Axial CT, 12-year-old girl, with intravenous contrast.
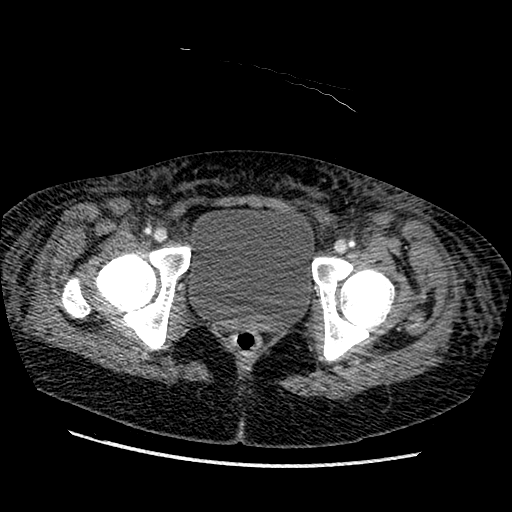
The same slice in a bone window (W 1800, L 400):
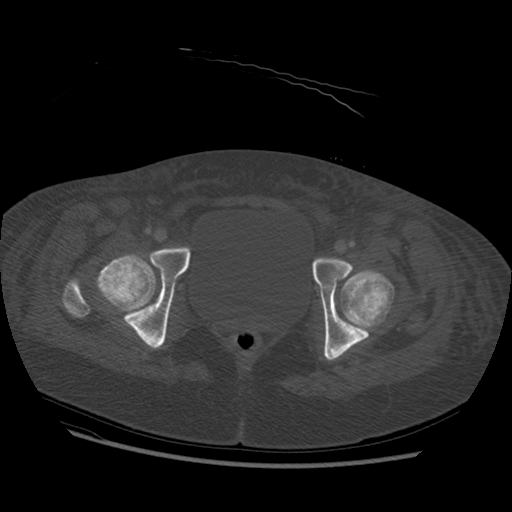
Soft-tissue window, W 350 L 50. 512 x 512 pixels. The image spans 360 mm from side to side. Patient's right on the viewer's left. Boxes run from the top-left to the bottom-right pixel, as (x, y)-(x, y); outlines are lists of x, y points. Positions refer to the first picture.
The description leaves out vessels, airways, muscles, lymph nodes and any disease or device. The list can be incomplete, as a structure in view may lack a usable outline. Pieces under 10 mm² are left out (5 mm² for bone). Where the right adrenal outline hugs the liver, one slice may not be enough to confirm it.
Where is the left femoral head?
Outline (365, 269) (379, 272) (390, 280) (394, 287) (394, 300) (389, 314) (381, 324) (374, 327) (364, 327) (349, 321) (343, 315) (340, 307) (340, 289) (342, 284) (351, 275).
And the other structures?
- Urinary bladder: outline (221, 210) (289, 212) (302, 216) (309, 223) (314, 242) (309, 261) (310, 298) (307, 311) (300, 320) (289, 321) (264, 315) (208, 320) (195, 310) (189, 296) (192, 231) (201, 216)
- Rectum: (227, 330)-(263, 358)
- Right femoral head: (61, 278)-(89, 318); outline (126, 254) (137, 256) (145, 261) (152, 269) (155, 279) (155, 288) (152, 295) (144, 304) (131, 311) (123, 310) (106, 299) (96, 284) (97, 276) (102, 268) (112, 259)
- Other bones: outline (184, 246) (189, 248) (189, 265) (175, 280) (165, 339) (158, 348) (152, 348) (145, 343) (134, 329) (122, 323) (124, 321) (123, 317) (147, 302) (152, 304) (159, 294) (162, 286) (160, 270) (151, 263) (149, 255) (162, 248); outline (320, 257) (337, 258) (352, 265) (352, 270) (348, 276) (336, 282) (334, 293) (336, 312) (343, 320) (346, 319) (357, 326) (366, 328) (369, 334) (365, 339) (354, 344) (333, 360) (328, 360) (323, 354) (325, 334) (323, 308) (319, 294) (320, 289) (312, 274) (312, 263) (316, 258)
- Outer skin contour: outline (217, 150) (297, 154) (354, 170) (446, 210) (474, 228) (495, 248) (510, 267) (510, 295) (487, 363) (461, 403) (423, 423) (348, 445) (267, 449) (196, 443) (146, 433) (55, 399) (36, 385) (16, 344) (1, 296) (3, 216) (30, 194) (50, 186) (127, 172) (178, 156)